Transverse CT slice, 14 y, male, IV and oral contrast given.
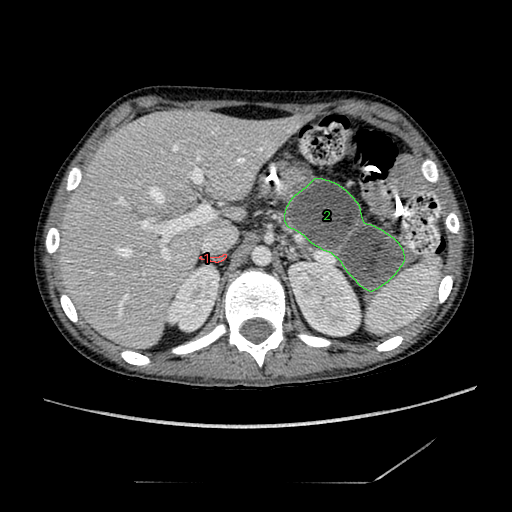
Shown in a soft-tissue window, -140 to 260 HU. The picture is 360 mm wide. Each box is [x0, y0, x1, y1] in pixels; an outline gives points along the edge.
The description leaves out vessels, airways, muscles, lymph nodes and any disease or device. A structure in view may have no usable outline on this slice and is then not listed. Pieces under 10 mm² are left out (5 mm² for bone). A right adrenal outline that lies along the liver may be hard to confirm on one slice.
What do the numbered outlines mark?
1: right adrenal
2: pancreas
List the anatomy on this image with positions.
| Label | Position |
|---|---|
| Vertebral canal | [242, 318, 270, 341] |
| Liver | outline 166,110 210,112 249,121 276,120 308,113 315,116 291,134 258,170 247,196 234,202 247,213 241,221 230,222 239,230 237,238 223,253 198,252 190,271 171,297 158,341 140,349 107,339 81,314 64,284 61,232 70,199 101,145 133,120 |
| Spleen | outline 417,264 424,264 440,273 437,288 427,306 415,319 399,329 385,334 375,334 369,331 364,325 364,317 372,299 400,273 |
| Stomach | [257, 162, 311, 199] |
| Pancreas | outline 314,178 329,180 345,189 358,203 363,221 383,230 401,246 404,254 402,265 378,288 369,291 360,286 335,256 286,225 286,206 |
| Small bowel | outline 360,124 390,134 402,152 407,152 415,158 421,175 432,186 431,189 413,189 404,201 401,216 395,222 385,221 370,213 368,204 360,195 356,168 346,158 352,134 |
| Large bowel | [296, 113, 353, 165]; outline 418,190 433,191 439,202 439,226 446,239 441,268 421,261 400,240 400,227 406,201 410,195 |
| Right adrenal | [199, 254, 226, 262] |
| Right kidney | [168, 264, 219, 332] |
| Left kidney | outline 298,261 330,264 343,273 361,310 361,322 354,331 344,336 333,336 317,331 307,322 296,301 288,274 289,266 |
| Bone | [46, 228, 59, 252]; outline 63,295 67,296 73,304 77,315 76,321 70,319 65,313 60,301; [67, 168, 81, 190]; [121, 351, 149, 365]; outline 220,325 224,327 225,331 206,346 185,354 178,354 173,351 175,348 179,346 185,345 207,335 217,326; outline 250,271 261,272 273,277 280,284 284,295 282,339 277,347 265,353 261,365 251,354 240,351 235,344 230,343 230,328 225,313 225,298 229,286 236,278 with a hole 256,316 269,320 276,329 267,339 257,345 238,332 244,320; [300, 334, 329, 347]; outline 395,336 400,336 402,338 401,342 396,347 386,351 377,349 377,347 380,344; [422, 160, 437, 181]; [438, 276, 452, 302]; [446, 213, 459, 232] |
| Body surface (skin) | outline 149,86 357,90 381,96 402,108 446,159 461,188 471,219 471,272 463,297 446,326 423,349 395,363 348,379 287,387 200,389 121,375 82,356 55,325 38,289 34,269 38,219 54,177 93,122 122,96 |